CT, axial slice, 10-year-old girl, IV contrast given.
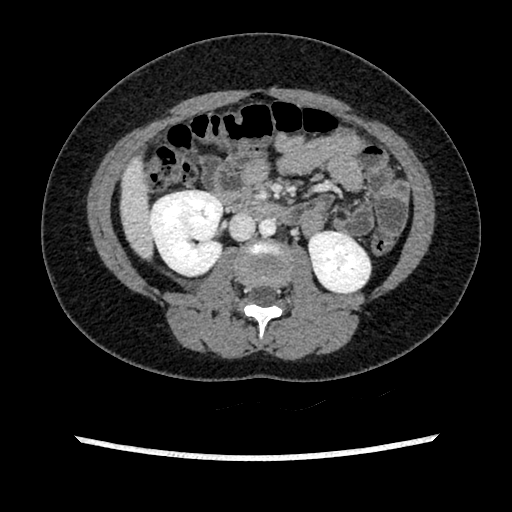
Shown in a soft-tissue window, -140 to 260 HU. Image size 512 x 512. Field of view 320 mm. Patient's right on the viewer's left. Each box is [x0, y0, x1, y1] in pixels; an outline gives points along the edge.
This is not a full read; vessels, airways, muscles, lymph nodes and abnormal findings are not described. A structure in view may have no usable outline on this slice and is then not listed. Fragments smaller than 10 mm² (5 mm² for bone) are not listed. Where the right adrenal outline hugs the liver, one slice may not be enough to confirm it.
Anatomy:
[{"structure": "liver", "location": ["outline 140,150 147,201 147,222 152,240 150,260 142,258 126,238 119,207 119,190 122,173 132,156"]},
{"structure": "large intestine", "location": ["outline 278,99 304,107 321,108 334,114 339,123 326,133 277,132 266,143 228,149 198,141 194,146 199,169 195,180 173,184 157,193 147,190 144,162 148,154 165,140 169,126 203,113 223,113 249,102 267,103", "outline 377,230 391,238 396,239 395,244 391,250 388,253 381,256 374,255 371,250 372,238"]},
{"structure": "right kidney", "location": ["outline 182,190 207,192 223,207 219,226 212,237 222,244 221,253 211,268 199,277 186,277 168,266 156,247 150,228 150,211 154,202 167,193"]},
{"structure": "small intestine", "location": ["outline 263,145 267,146 269,153 269,176 267,179 259,181 250,195 227,191 215,194 202,185 201,168 198,159 200,154 210,152 224,157 227,150", "outline 339,126 351,126 363,138 381,146 389,155 397,175 409,184 407,217 397,236 376,227 361,236 336,229 320,229 306,239 298,223 278,220 278,214 287,206 322,193 335,195 330,213 343,219 371,195 368,190 350,193 319,169 301,177 291,177 280,174 275,167 278,153 274,141 278,134 326,136"]},
{"structure": "duodenum", "location": ["outline 222,194 237,194 254,200 272,202 281,206 281,209 269,217 257,219 248,213 233,212 228,206 221,201 220,196"]},
{"structure": "spinal canal", "location": ["outline 259,285 270,286 275,290 276,299 273,304 269,306 262,306 250,300 250,292 256,286"]},
{"structure": "left kidney", "location": ["outline 320,231 337,231 346,234 365,250 371,263 371,274 360,289 349,293 337,293 320,283 314,272 308,248 310,238"]},
{"structure": "bones", "location": ["outline 251,304 264,308 276,306 280,309 281,313 276,317 270,318 266,323 263,332 260,333 258,321 253,316 247,315 244,311 244,309", "[252, 244, 272, 252]"]},
{"structure": "skin surface", "location": ["outline 249,32 314,38 367,60 405,88 433,115 453,142 469,174 479,209 481,240 465,292 452,313 429,337 379,367 326,381 285,381 265,377 195,381 161,375 130,365 91,341 66,315 50,283 42,254 42,208 50,173 74,127 114,85 155,58 208,38"]}]